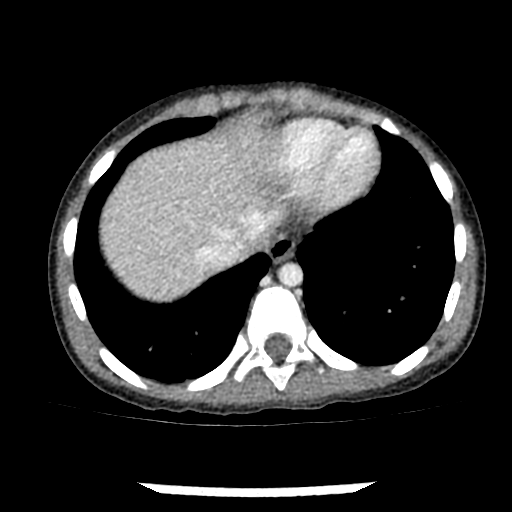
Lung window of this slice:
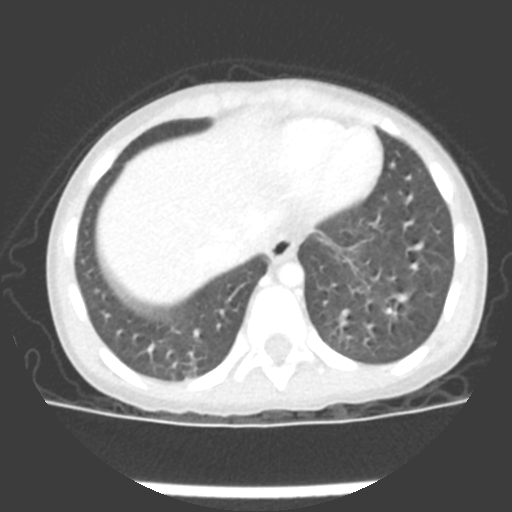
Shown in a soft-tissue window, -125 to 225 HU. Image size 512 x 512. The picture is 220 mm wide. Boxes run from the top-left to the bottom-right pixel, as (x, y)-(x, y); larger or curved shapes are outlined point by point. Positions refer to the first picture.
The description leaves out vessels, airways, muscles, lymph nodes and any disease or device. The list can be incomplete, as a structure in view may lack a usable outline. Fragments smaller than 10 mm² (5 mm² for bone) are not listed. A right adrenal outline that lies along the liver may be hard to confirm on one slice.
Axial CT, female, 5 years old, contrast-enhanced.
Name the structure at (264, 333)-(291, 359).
Vertebral canal.
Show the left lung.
Outline (377, 128) (402, 140) (417, 153) (447, 205) (453, 229) (453, 274) (437, 324) (418, 347) (390, 363) (363, 363) (333, 349) (318, 334) (308, 316) (304, 300) (304, 268) (297, 253) (308, 236) (322, 233) (319, 229) (322, 222) (363, 200) (376, 185) (384, 158); area 43.0 cm².
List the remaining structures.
- Right lung: outline (181, 118) (208, 118) (213, 122) (204, 131) (163, 141) (138, 153) (125, 164) (103, 199) (95, 225) (95, 246) (107, 280) (126, 301) (150, 307) (168, 307) (258, 254) (265, 255) (268, 263) (249, 298) (235, 340) (222, 361) (202, 375) (165, 381) (135, 371) (100, 338) (76, 279) (74, 258) (82, 211) (96, 183) (135, 138) (153, 126); area 30.0 cm²
- Liver: outline (255, 107) (267, 107) (273, 112) (271, 127) (261, 140) (259, 155) (268, 182) (285, 204) (285, 220) (266, 243) (247, 257) (228, 241) (215, 244) (209, 251) (214, 271) (178, 297) (155, 299) (138, 293) (115, 271) (102, 244) (100, 219) (112, 191) (128, 168) (146, 152) (209, 134) (238, 113); area 41.5 cm²
- Heart: outline (299, 117) (326, 118) (343, 126) (363, 125) (373, 134) (379, 154) (377, 173) (369, 188) (322, 219) (311, 222) (300, 218) (273, 184) (264, 168) (261, 153) (262, 143) (271, 132); area 16.9 cm²
- Esophagus: (269, 238)-(295, 263); area 1.0 cm²
- Bone: (63, 218)-(76, 255); (69, 285)-(85, 319); (89, 151)-(114, 182); outline (101, 349) (105, 349) (108, 351) (117, 360) (133, 372) (145, 387) (136, 386) (114, 372) (102, 359) (100, 355); outline (240, 335) (245, 340) (248, 348) (233, 363) (223, 380) (209, 388) (201, 390) (188, 389) (189, 385) (193, 381) (215, 369) (229, 356); outline (275, 286) (293, 295) (306, 329) (303, 342) (313, 356) (310, 360) (299, 359) (292, 363) (293, 371) (281, 390) (261, 365) (250, 368) (239, 381) (234, 377) (252, 349) (248, 337) (248, 325) (256, 298) (263, 290) with a hole (275, 331) (288, 334) (293, 344) (286, 358) (292, 363) (281, 368) (270, 366) (272, 361) (263, 349) (264, 339) (269, 333); outline (312, 330) (315, 332) (320, 340) (330, 349) (353, 362) (356, 366) (355, 368) (351, 370) (341, 370) (328, 365) (307, 343) (308, 335); (382, 119)-(398, 133); (392, 347)-(427, 375); (430, 163)-(452, 199); (444, 282)-(460, 320); (454, 224)-(466, 261)
- Body surface (skin): outline (282, 80) (326, 84) (375, 100) (418, 127) (452, 163) (475, 208) (485, 251) (483, 303) (467, 348) (441, 374) (405, 393) (310, 410) (275, 410) (242, 416) (159, 412) (131, 405) (102, 391) (79, 371) (66, 352) (56, 327) (49, 294) (48, 254) (52, 228) (74, 175) (108, 133) (137, 112) (168, 96) (213, 84)